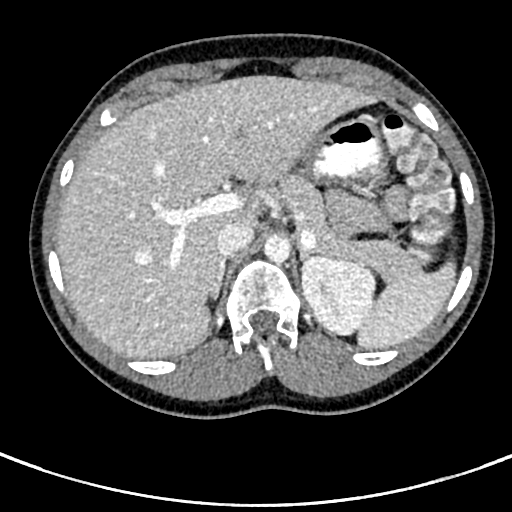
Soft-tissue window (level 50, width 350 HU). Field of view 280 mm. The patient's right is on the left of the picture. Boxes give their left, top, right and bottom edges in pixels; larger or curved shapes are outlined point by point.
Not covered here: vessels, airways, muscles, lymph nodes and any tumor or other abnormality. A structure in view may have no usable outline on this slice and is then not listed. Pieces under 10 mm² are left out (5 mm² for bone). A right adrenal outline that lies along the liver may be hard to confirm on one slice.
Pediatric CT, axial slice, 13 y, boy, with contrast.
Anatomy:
Liver at outline (255, 76) (293, 78) (350, 88) (369, 94) (379, 102) (334, 118) (304, 143) (290, 167) (263, 195) (261, 204) (265, 220) (259, 228) (254, 229) (236, 220) (226, 221) (219, 227) (217, 260) (206, 298) (211, 319) (204, 339) (196, 347) (164, 359) (119, 357) (84, 324) (64, 283) (57, 232) (62, 203) (72, 176) (98, 137) (137, 108) (199, 86); 143.7 cm². Right adrenal gland: outline (223, 256) (226, 259) (224, 273) (217, 297) (215, 300) (212, 300) (210, 298) (210, 294) (219, 263); 1.0 cm². Spinal canal at left=250, top=310, right=277, bottom=333. Pancreas at outline (289, 175) (300, 176) (316, 188) (321, 196) (325, 218) (334, 230) (353, 241) (374, 239) (396, 243) (420, 264) (421, 272) (404, 275) (388, 283) (373, 268) (363, 263) (311, 253) (316, 237) (302, 226) (280, 189) (282, 179); 13.8 cm². Stomach at outline (355, 119) (366, 120) (379, 130) (386, 160) (383, 177) (375, 181) (343, 184) (319, 184) (306, 177) (300, 169) (300, 158) (308, 144) (316, 136) (337, 124); 13.5 cm². Left kidney at outline (313, 257) (352, 262) (365, 267) (374, 276) (371, 303) (355, 329) (348, 334) (335, 333) (323, 326) (303, 295) (301, 268) (306, 260); 13.2 cm². Small intestine: outline (393, 182) (405, 184) (410, 193) (406, 202) (408, 220) (406, 222) (395, 221) (392, 224) (398, 233) (396, 239) (373, 231) (358, 232) (349, 236) (336, 228) (328, 219) (324, 197) (326, 189) (344, 189) (378, 206) (383, 190); 9.8 cm². Spleen: outline (449, 260) (455, 262) (455, 281) (442, 307) (427, 325) (407, 339) (388, 347) (369, 349) (358, 344) (357, 331) (387, 286) (405, 277) (438, 270); 14.5 cm². Large intestine at outline (389, 111) (397, 113) (429, 136) (439, 148) (439, 159) (452, 171) (451, 186) (456, 194) (453, 226) (437, 259) (427, 267) (407, 250) (411, 240) (409, 200) (412, 192) (404, 174) (396, 167) (396, 159) (389, 151) (381, 127) (381, 119); 18.9 cm². The bones are at outline (51, 252) (53, 252) (58, 259) (62, 278) (62, 290) (60, 290) (57, 287) (50, 273) (48, 258); left=60, top=160, right=73, bottom=185; left=100, top=110, right=115, bottom=125; left=128, top=361, right=174, bottom=374; outline (256, 261) (277, 267) (299, 300) (297, 339) (293, 348) (290, 346) (291, 338) (277, 329) (280, 315) (274, 310) (261, 308) (248, 316) (252, 333) (248, 342) (239, 343) (241, 352) (236, 351) (233, 340) (235, 333) (226, 305) (238, 275) (246, 266); left=259, top=345, right=271, bottom=369; left=353, top=351, right=397, bottom=365; outline (419, 103) (424, 105) (430, 111) (437, 124) (436, 130) (426, 125) (417, 116) (414, 107); outline (466, 267) (469, 267) (471, 270) (471, 278) (469, 284) (457, 303) (449, 310) (447, 308) (449, 301) (453, 295) (461, 274); left=460, top=173, right=473, bottom=203. The skin surface is at outline (246, 32) (324, 34) (360, 42) (386, 54) (408, 70) (451, 115) (475, 151) (489, 185) (495, 220) (493, 262) (475, 314) (457, 342) (428, 373) (397, 395) (366, 409) (339, 415) (268, 409) (222, 419) (192, 419) (149, 409) (107, 387) (76, 360) (50, 324) (34, 286) (28, 236) (36, 190) (50, 157) (90, 99) (119, 70) (153, 50) (197, 38).